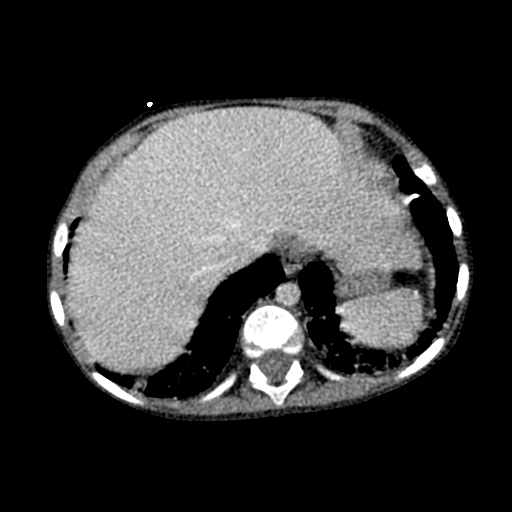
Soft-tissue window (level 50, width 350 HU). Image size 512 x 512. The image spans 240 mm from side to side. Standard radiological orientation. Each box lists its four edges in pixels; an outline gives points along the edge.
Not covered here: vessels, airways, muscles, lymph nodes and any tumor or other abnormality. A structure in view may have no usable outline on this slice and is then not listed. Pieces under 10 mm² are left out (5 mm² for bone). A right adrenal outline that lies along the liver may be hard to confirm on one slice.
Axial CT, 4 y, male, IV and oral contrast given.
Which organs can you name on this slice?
Liver, right lung, vertebral canal, esophagus, left lung, spleen and stomach.
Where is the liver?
Outline (238, 106) (297, 109) (313, 114) (339, 142) (343, 162) (348, 167) (383, 159) (392, 170) (419, 248) (420, 267) (398, 270) (378, 265) (345, 273) (304, 236) (279, 227) (272, 232) (264, 252) (217, 283) (184, 348) (166, 366) (148, 374) (125, 373) (102, 366) (85, 346) (66, 306) (72, 242) (92, 192) (121, 160) (162, 124) (189, 114).
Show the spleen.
Outline (400, 287) (413, 288) (423, 298) (423, 326) (416, 331) (417, 336) (411, 342) (399, 349) (371, 347) (354, 343) (353, 335) (340, 330) (341, 315) (335, 310) (339, 304) (367, 294).
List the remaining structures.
- Right lung: left=121, top=377, right=130, bottom=384; outline (269, 256) (281, 269) (283, 277) (267, 291) (254, 283) (247, 288) (247, 302) (243, 308) (236, 309) (240, 321) (235, 341) (212, 383) (202, 391) (182, 397) (156, 396) (148, 386) (148, 379) (182, 355) (190, 356) (193, 353) (192, 343) (200, 326) (208, 321) (208, 306) (218, 289)
- Vertebral canal: outline (271, 351) (280, 352) (285, 355) (289, 360) (289, 367) (285, 375) (278, 381) (270, 379) (266, 376) (259, 364) (261, 357)
- Esophagus: outline (294, 240) (301, 240) (306, 243) (310, 248) (312, 254) (306, 262) (297, 268) (287, 270) (282, 260) (282, 248) (285, 244)
- Left lung: outline (314, 263) (320, 264) (326, 268) (329, 273) (329, 281) (331, 284) (330, 293) (332, 296) (333, 305) (332, 310) (328, 313) (322, 309) (316, 309) (314, 305) (311, 304) (307, 306) (302, 294) (302, 288) (300, 286) (300, 273) (310, 264); outline (397, 156) (403, 158) (413, 175) (438, 203) (445, 214) (451, 232) (451, 244) (457, 264) (457, 278) (449, 306) (441, 319) (437, 302) (438, 275) (435, 255) (416, 221) (413, 211) (414, 202) (423, 193) (412, 191) (402, 185) (402, 178) (394, 168) (394, 159)
- Stomach: outline (370, 269) (388, 270) (389, 286) (360, 294) (338, 294) (336, 285) (343, 277) (358, 274)
- Bone: left=51, top=292, right=64, bottom=324; left=54, top=224, right=67, bottom=255; outline (95, 373) (109, 380) (138, 401) (130, 401) (111, 392) (97, 381) (93, 375); outline (231, 378) (233, 379) (230, 385) (217, 395) (205, 399) (209, 394); outline (264, 306) (275, 306) (281, 308) (289, 313) (296, 322) (296, 327) (292, 334) (280, 347) (269, 347) (263, 349) (254, 342) (247, 341) (245, 337) (244, 328) (248, 318) (256, 310); outline (294, 361) (296, 361) (299, 364) (302, 373) (298, 381) (289, 390) (283, 399) (282, 403) (280, 404) (275, 403) (271, 397) (263, 390) (254, 387) (253, 383) (250, 380) (251, 367) (254, 364) (265, 376) (266, 383) (270, 386) (277, 388) (288, 381) (286, 379) (286, 375); outline (439, 339) (442, 339) (443, 343) (436, 354) (429, 361) (415, 371) (407, 375) (400, 376) (400, 374) (403, 371) (412, 365) (435, 341); left=415, top=165, right=435, bottom=183; left=447, top=208, right=460, bottom=234; left=457, top=265, right=468, bottom=298
- Body surface (skin): outline (275, 96) (330, 96) (366, 104) (396, 123) (433, 164) (462, 219) (471, 256) (469, 293) (457, 337) (448, 351) (415, 379) (346, 407) (233, 421) (169, 419) (130, 407) (107, 394) (81, 371) (62, 343) (50, 316) (46, 291) (47, 257) (50, 235) (59, 212) (91, 155) (114, 132) (143, 112) (190, 100)